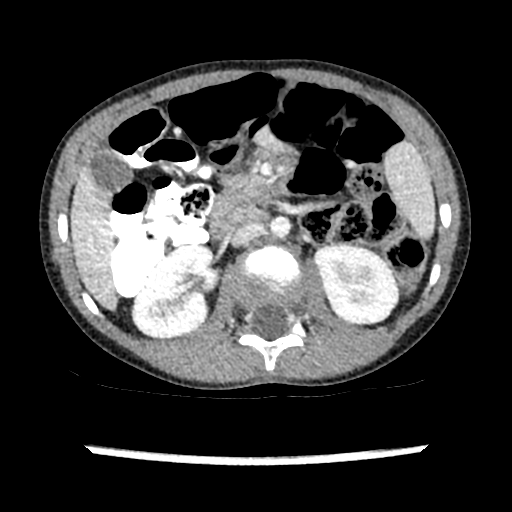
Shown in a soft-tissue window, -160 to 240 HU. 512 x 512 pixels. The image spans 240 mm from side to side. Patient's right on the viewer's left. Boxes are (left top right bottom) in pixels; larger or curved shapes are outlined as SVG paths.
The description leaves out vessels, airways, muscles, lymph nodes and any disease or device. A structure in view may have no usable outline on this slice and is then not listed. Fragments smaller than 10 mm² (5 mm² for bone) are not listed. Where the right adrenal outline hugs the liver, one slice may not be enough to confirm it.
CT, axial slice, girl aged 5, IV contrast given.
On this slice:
The liver is at outline M82 172L89 184L108 199L112 248L109 276L116 300L113 311L102 306L90 293L76 266L71 233V209L75 187Z. The gallbladder is at (85 150 133 192). Small intestine at outline M155 104L163 109L169 124L165 135L187 140L197 149L198 164L183 175H176L154 166L135 169L123 155L103 142L108 132L120 121Z; outline M265 126H267L271 135L276 140L284 144L294 146L298 149L297 160L293 166H277L265 159L253 155L252 152L254 149V144L252 140L255 135Z. Large intestine at outline M256 70L329 84L359 94L381 106L407 134L408 140L398 141L384 152L381 170L397 205L429 252L424 273L412 295L404 293L387 260L370 247L327 243L314 249L309 245L298 228L297 216L334 205L338 200L334 196L294 197L283 192V184L293 172L301 148L275 137L266 124L255 133L237 164L211 177L216 192L206 219L208 242H186L174 247L156 263L132 297L118 296L111 274L114 244L110 196L137 180L161 174L179 178L186 176L198 167L202 159L201 151L184 131L170 123L166 101L183 92Z. The right kidney is at outline M185 245L208 247L212 252L210 266L219 271L216 287L202 292L207 317L199 327L186 335L151 337L132 321V305L157 265L168 254Z. The duodenum is at outline M222 190L235 194L252 196L260 210L271 214L270 221L235 223L230 226L215 243H212L209 231L210 214L216 198Z. Pancreas: (225 172 259 193). The spinal canal is at (250 302 290 340). The left kidney is at outline M327 245L365 248L385 261L399 291L398 301L387 317L374 323L358 324L341 319L334 312L314 258L316 251Z. Spleen: outline M400 142H410L417 149L432 183L436 213L434 232L428 240H425L418 233L399 205L384 171L383 161L386 154Z. Skeleton at (58 214 67 241); (83 294 98 314); outline M298 322L304 332V335L300 337L303 344L300 346H290L283 349L277 355L274 362V367L271 370L266 369L264 356L257 349L250 345H244L239 341V339L244 334H253L268 342H271L280 337L292 333V328Z; (245 246 299 285); (430 264 439 284); (440 204 451 227). The outer skin contour is at outline M284 59L327 62L369 74L401 89L428 112L451 145L465 180L470 211V239L465 266L451 298L432 327L404 353L362 377L320 387L262 385L227 391L174 385L101 348L82 331L56 295L46 273L40 246V199L46 171L68 130L92 108L126 88L193 64Z.